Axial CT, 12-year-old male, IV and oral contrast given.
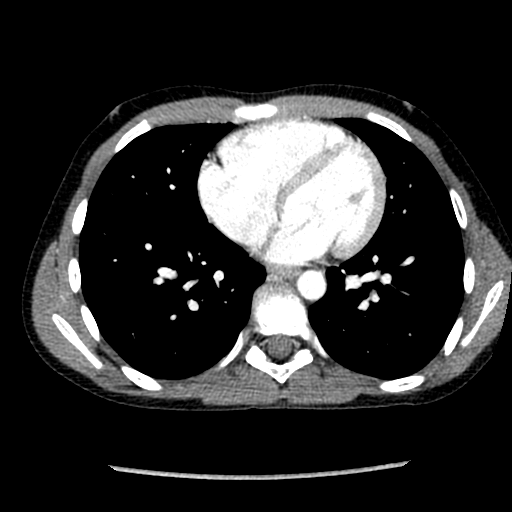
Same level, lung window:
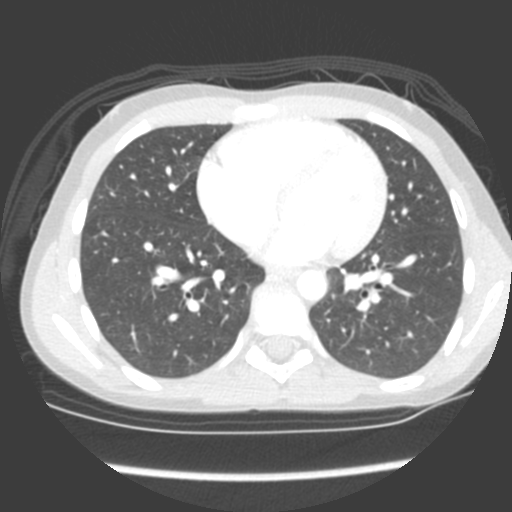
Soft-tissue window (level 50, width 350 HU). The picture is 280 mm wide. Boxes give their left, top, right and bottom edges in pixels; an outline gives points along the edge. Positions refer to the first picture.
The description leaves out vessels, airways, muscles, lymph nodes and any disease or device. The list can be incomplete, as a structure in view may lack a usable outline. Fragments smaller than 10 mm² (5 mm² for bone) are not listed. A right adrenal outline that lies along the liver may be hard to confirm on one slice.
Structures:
The spinal canal is at left=267, top=336, right=291, bottom=358. The right lung is at outline (192, 124) (231, 126) (201, 160) (195, 183) (197, 200) (207, 222) (261, 266) (265, 276) (252, 291) (247, 320) (224, 355) (205, 369) (185, 377) (156, 377) (131, 365) (102, 334) (82, 288) (80, 239) (90, 198) (111, 160) (133, 140) (151, 130) with a hole (159, 265) (175, 269) (179, 278) (159, 286) (153, 284) (151, 279) with a hole (216, 269) (224, 271) (219, 287) (211, 277) with a hole (192, 278) (199, 281) (184, 292) (182, 283) with a hole (190, 297) (200, 304) (196, 312) (190, 311) (185, 304); 91.9 cm². Left lung at outline (350, 118) (389, 130) (425, 157) (447, 192) (461, 239) (462, 293) (453, 323) (434, 355) (415, 371) (400, 377) (371, 375) (336, 360) (322, 344) (309, 316) (310, 309) (328, 291) (327, 273) (331, 268) (339, 269) (345, 292) (359, 290) (373, 282) (397, 288) (392, 282) (392, 274) (380, 267) (349, 273) (341, 266) (370, 242) (382, 222) (387, 201) (394, 198) (388, 192) (388, 177) (375, 152) (358, 134) (341, 123) with a hole (374, 253) (380, 257) (375, 266) (371, 263) with a hole (411, 254) (416, 256) (414, 262) (399, 268) (397, 265) with a hole (372, 286) (378, 290) (381, 299) (366, 312) (361, 312) (356, 306); 65.0 cm². Heart at outline (290, 117) (319, 120) (344, 130) (367, 147) (381, 168) (384, 204) (379, 223) (370, 237) (343, 259) (307, 265) (265, 259) (222, 232) (202, 206) (198, 180) (208, 153) (241, 128); 65.1 cm². Esophagus at left=273, top=265, right=292, bottom=276. Bones at outline (54, 314) (58, 315) (69, 324) (86, 348) (101, 363) (100, 367) (97, 368) (60, 331) (52, 318); left=68, top=259, right=80, bottom=291; left=72, top=200, right=86, bottom=233; left=81, top=306, right=98, bottom=339; outline (143, 120) (147, 122) (149, 129) (135, 136) (120, 149) (116, 150) (115, 148) (122, 136); outline (124, 366) (131, 368) (151, 378) (160, 386) (159, 389) (151, 390) (143, 388) (138, 385) (124, 373) (122, 369); outline (240, 335) (242, 338) (242, 343) (239, 350) (234, 357) (225, 365) (221, 365) (236, 345); left=235, top=104, right=277, bottom=119; outline (252, 346) (256, 346) (261, 350) (265, 356) (265, 359) (268, 362) (279, 366) (290, 362) (294, 359) (294, 356) (300, 350) (305, 349) (309, 351) (312, 360) (309, 363) (294, 370) (283, 382) (280, 382) (267, 372) (262, 371) (253, 366) (246, 360) (246, 355); left=256, top=294, right=309, bottom=339; left=314, top=338, right=324, bottom=354; outline (371, 112) (387, 118) (398, 124) (405, 130) (410, 139) (408, 140) (389, 127) (370, 119) (367, 116); left=381, top=376, right=423, bottom=391; outline (460, 318) (462, 321) (462, 328) (458, 340) (453, 349) (448, 354) (446, 354) (444, 348) (446, 340) (455, 323); left=450, top=190, right=466, bottom=227; outline (500, 281) (503, 286) (495, 304) (483, 319) (471, 339) (467, 344) (463, 345) (463, 339) (472, 330) (481, 315) (488, 292); left=464, top=259, right=474, bottom=292. The skin surface is at outline (319, 83) (379, 90) (405, 100) (427, 114) (463, 154) (510, 232) (510, 301) (493, 349) (480, 370) (450, 395) (424, 405) (368, 409) (176, 411) (138, 408) (108, 401) (78, 387) (50, 368) (37, 354) (26, 334) (21, 311) (22, 287) (44, 217) (76, 150) (89, 132) (122, 102) (161, 88) (205, 85) (266, 91).